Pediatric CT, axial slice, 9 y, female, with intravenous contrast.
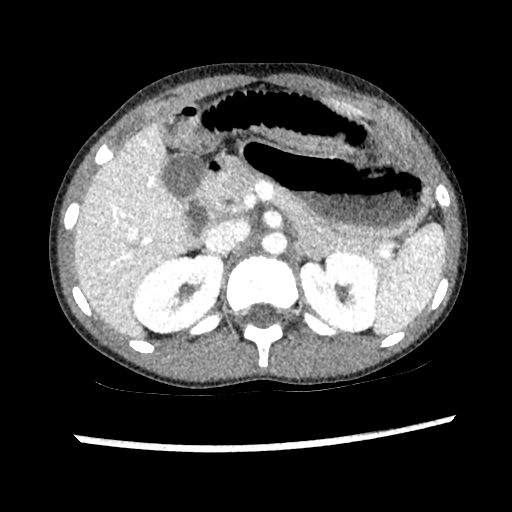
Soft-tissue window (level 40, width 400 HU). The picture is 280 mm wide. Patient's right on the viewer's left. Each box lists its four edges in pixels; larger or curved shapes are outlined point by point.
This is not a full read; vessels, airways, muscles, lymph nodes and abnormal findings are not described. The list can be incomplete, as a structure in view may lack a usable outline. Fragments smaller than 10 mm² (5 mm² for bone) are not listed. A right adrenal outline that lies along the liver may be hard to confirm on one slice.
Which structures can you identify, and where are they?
| Label | Position |
|---|---|
| Liver | outline (152, 125) (157, 128) (162, 142) (159, 183) (162, 190) (181, 206) (189, 243) (179, 253) (154, 265) (137, 283) (130, 306) (143, 334) (135, 337) (111, 327) (91, 306) (78, 275) (74, 240) (84, 198) (98, 172) (132, 137); outline (326, 97) (331, 97) (348, 102) (361, 109) (365, 114) (363, 115) (353, 112) (336, 110) (324, 101) (323, 99); area 43.2 cm² |
| Right kidney | outline (199, 255) (215, 256) (223, 265) (221, 285) (211, 307) (194, 323) (176, 331) (161, 333) (144, 325) (133, 310) (133, 297) (141, 281) (165, 261) (178, 257) (193, 259); area 15.8 cm² |
| Large bowel | outline (190, 104) (197, 105) (199, 107) (199, 112) (189, 132) (195, 138) (207, 144) (219, 142) (219, 145) (215, 150) (204, 154) (198, 154) (192, 151) (168, 147) (164, 144) (158, 128) (158, 123) (169, 113); outline (269, 134) (326, 142) (342, 148) (359, 152) (366, 155) (367, 157) (365, 158) (298, 149) (269, 138) (267, 136); outline (377, 122) (386, 123) (403, 137) (423, 164) (425, 168) (424, 174) (405, 164) (392, 161) (384, 155) (376, 130); area 11.2 cm² |
| Gallbladder | left=160, top=153, right=206, bottom=200; area 5.2 cm² |
| Duodenum | outline (211, 158) (218, 159) (222, 163) (223, 168) (207, 188) (205, 198) (219, 212) (219, 216) (204, 235) (200, 246) (196, 248) (192, 244) (184, 204) (190, 198) (195, 196) (203, 187) (207, 178) (207, 162); area 4.7 cm² |
| Small bowel | outline (250, 86) (275, 86) (305, 92) (335, 112) (361, 119) (374, 132) (379, 152) (369, 153) (330, 141) (277, 132) (229, 135) (213, 141) (206, 141) (191, 132) (207, 99); area 22.3 cm² |
| Pancreas | outline (230, 156) (240, 159) (249, 169) (261, 177) (254, 184) (251, 193) (243, 199) (242, 202) (244, 208) (233, 213) (218, 209) (207, 197) (210, 187) (225, 169) (225, 160); outline (276, 186) (314, 219) (334, 230) (383, 239) (378, 253) (390, 264) (381, 279) (378, 278) (378, 269) (375, 262) (368, 256) (351, 249) (335, 249) (318, 258) (310, 256) (298, 243) (292, 221) (269, 199) (274, 195); area 14.5 cm² |
| Stomach | outline (253, 136) (293, 150) (410, 168) (426, 180) (431, 190) (425, 215) (414, 227) (395, 236) (365, 235) (333, 227) (314, 217) (283, 188) (243, 161) (240, 145); area 32.8 cm² |
| Vertebral canal | left=244, top=303, right=281, bottom=329 |
| Left kidney | outline (336, 251) (349, 251) (364, 256) (376, 269) (373, 321) (361, 331) (345, 331) (326, 322) (308, 303) (302, 289) (301, 267) (308, 262) (323, 266) (326, 257); area 14.5 cm² |
| Spleen | outline (433, 222) (441, 226) (445, 239) (445, 258) (435, 289) (421, 311) (407, 325) (391, 333) (376, 333) (373, 326) (381, 281) (410, 235); area 14.8 cm² |
| Bone | left=64, top=203, right=79, bottom=228; left=72, top=287, right=91, bottom=315; left=95, top=144, right=112, bottom=164; left=129, top=340, right=153, bottom=353; left=191, top=315, right=218, bottom=334; outline (252, 256) (274, 258) (285, 263) (291, 270) (298, 295) (289, 307) (278, 307) (261, 301) (235, 311) (229, 304) (227, 298) (229, 277) (241, 261); outline (274, 324) (277, 324) (281, 328) (282, 335) (278, 339) (270, 343) (267, 354) (267, 365) (261, 366) (259, 364) (260, 356) (258, 346) (254, 341) (246, 338) (244, 336) (244, 332) (248, 325) (265, 329); outline (307, 313) (317, 318) (323, 323) (327, 324) (330, 328) (332, 327) (335, 330) (335, 333) (331, 335) (323, 335) (314, 331) (305, 320) (305, 314); left=381, top=331, right=403, bottom=346; left=431, top=279, right=447, bottom=309; left=436, top=185, right=449, bottom=205 |
| Body surface (skin) | outline (238, 62) (316, 64) (372, 83) (394, 98) (423, 126) (453, 171) (463, 198) (467, 223) (467, 254) (459, 292) (445, 319) (426, 340) (379, 371) (357, 379) (320, 385) (252, 381) (211, 389) (174, 387) (140, 375) (99, 352) (75, 330) (60, 306) (50, 269) (50, 222) (58, 190) (77, 152) (124, 102) (152, 82) (189, 68) |